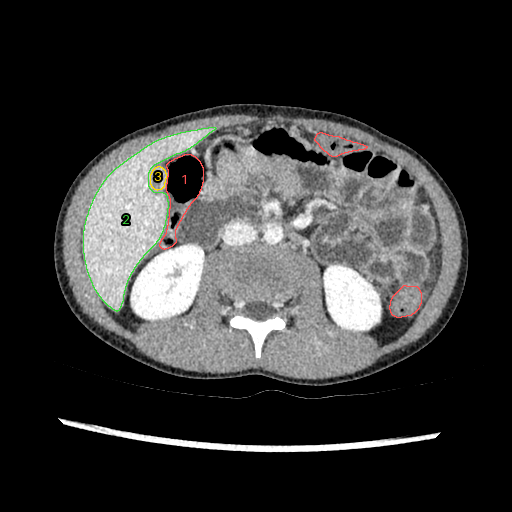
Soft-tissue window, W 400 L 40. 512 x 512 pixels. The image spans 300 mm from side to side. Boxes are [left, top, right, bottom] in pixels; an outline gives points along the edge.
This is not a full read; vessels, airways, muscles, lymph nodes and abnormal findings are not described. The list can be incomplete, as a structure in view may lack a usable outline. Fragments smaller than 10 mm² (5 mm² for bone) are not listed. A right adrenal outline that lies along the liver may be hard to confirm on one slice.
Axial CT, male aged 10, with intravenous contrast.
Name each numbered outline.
1: large intestine
2: liver
3: gallbladder
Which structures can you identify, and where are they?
[{"structure": "liver", "location": ["outline 208,127 216,128 190,148 150,169 149,187 167,196 165,225 159,239 131,273 119,310 112,309 94,289 83,253 84,224 96,192 116,167 152,142"]},
{"structure": "right kidney", "location": ["outline 183,245 197,246 204,254 199,285 193,301 186,310 176,315 158,319 140,317 132,310 130,304 131,291 138,275 155,256"]},
{"structure": "gallbladder", "location": ["[150, 166, 166, 190]"]},
{"structure": "large intestine", "location": ["outline 184,154 191,154 200,161 203,167 203,182 199,194 186,210 175,230 176,242 172,246 163,249 159,246 159,243 166,232 170,207 170,199 165,188 168,175 166,164", "outline 319,132 333,136 339,136 347,140 363,144 367,147 364,149 345,152 337,156 331,156 324,151 314,140 316,134", "[389, 285, 421, 317]"]},
{"structure": "duodenum", "location": ["outline 235,193 248,194 257,200 267,218 267,223 263,228 256,228 243,220 231,221 223,230 218,243 212,248 205,248 194,243 183,243 177,238 176,232 194,203 200,200 224,198"]},
{"structure": "small intestine", "location": ["outline 268,125 289,130 334,160 347,153 372,150 392,159 412,177 417,184 416,202 430,214 435,226 435,241 426,251 428,271 421,283 404,284 397,280 383,283 349,265 318,261 312,254 311,235 328,212 345,207 329,198 316,194 287,198 274,191 269,180 260,177 250,177 243,190 226,196 211,198 204,193 205,182 215,172 215,144 224,140 245,144"]},
{"structure": "left kidney", "location": ["outline 331,265 346,266 373,286 381,303 380,318 375,326 364,331 355,331 347,329 333,320 326,306 323,281 324,271"]},
{"structure": "bones", "location": ["outline 237,315 242,316 244,318 249,318 256,322 263,322 268,319 278,317 285,322 285,326 281,330 272,329 267,333 261,345 260,356 258,358 255,354 255,346 251,334 244,328 235,328 230,324 230,320"]},
{"structure": "skin surface", "location": ["outline 228,104 294,106 341,114 405,144 439,174 463,217 467,236 467,269 453,313 426,345 380,371 335,385 297,385 258,375 192,379 160,371 122,353 78,319 64,297 54,260 60,209 76,177 104,149 136,130 188,112"]}]